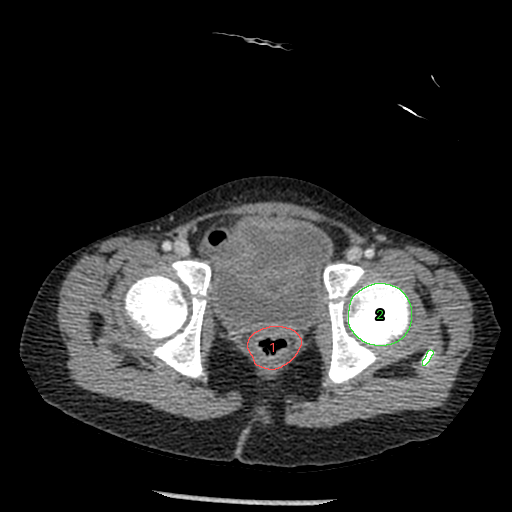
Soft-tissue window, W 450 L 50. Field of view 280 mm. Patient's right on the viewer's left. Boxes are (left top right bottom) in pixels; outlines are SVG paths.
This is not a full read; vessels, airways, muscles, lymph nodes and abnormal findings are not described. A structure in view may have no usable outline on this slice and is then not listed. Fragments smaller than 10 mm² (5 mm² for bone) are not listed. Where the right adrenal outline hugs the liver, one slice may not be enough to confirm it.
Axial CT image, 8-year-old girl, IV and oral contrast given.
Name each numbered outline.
1: rectum
2: left femoral head
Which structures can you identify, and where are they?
The large intestine is at outline M215 227L227 230V237L220 251L217 254L209 257L201 249V240L204 234L209 229Z; about 1.8 cm² on this slice. The urinary bladder is at outline M250 219L298 221L328 238L331 248L319 274L322 313L317 319L303 326L269 322L239 329L220 319L214 294L216 261L238 225Z; about 32.1 cm² on this slice. Rectum at outline M269 326L290 328L301 338V345L295 356L286 364L275 369H268L256 365L247 348L249 337L254 332Z; about 5.5 cm² on this slice. The right femoral head is at outline M149 276H164L173 280L179 286L185 301L186 314L183 322L177 330L164 337L153 338L142 334L131 323L126 312L125 301L131 287L138 280Z; about 9.1 cm² on this slice. The left femoral head is at outline M374 283H385L399 288L411 306L409 329L401 339L391 344L366 343L353 333L348 324V310L352 296L362 288Z; (422 349 433 365); about 10.1 cm² on this slice. The other bones are at outline M194 297L200 301L205 300L199 336L202 374L196 377L186 375L176 370L155 355L153 351L184 331L190 322L193 313L192 298Z; outline M185 260L204 263L209 267L210 278L208 286L206 288L205 295L201 294L198 291L193 294L190 288L177 274V270L172 266L175 262Z; outline M336 264H349L353 266H358L363 270V273L343 297L338 296L330 299L328 297L329 292L325 286L323 276L324 271L328 266Z; outline M341 301H343V326L347 335L353 338L361 346L368 349L376 358L354 376L338 383L333 381L328 374L332 360V330L329 304L330 302L335 304Z. The outer skin contour is at outline M255 176L289 177L320 186L372 220L443 252L481 283L497 321L496 340L471 393L436 435L372 457L335 465L274 467L206 461L157 451L110 435L70 417L43 397L24 363L20 342L30 307L52 269L69 254L94 240L157 218L219 185Z.